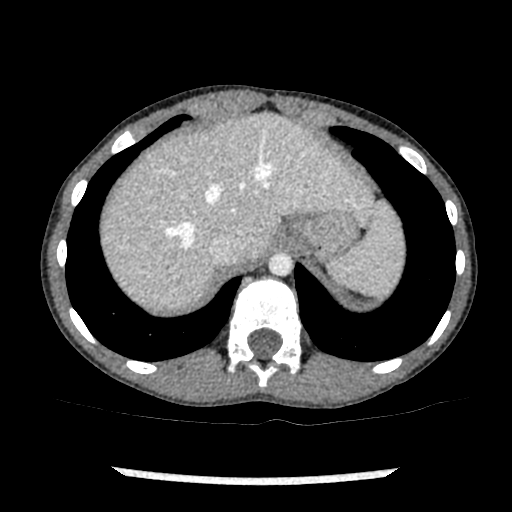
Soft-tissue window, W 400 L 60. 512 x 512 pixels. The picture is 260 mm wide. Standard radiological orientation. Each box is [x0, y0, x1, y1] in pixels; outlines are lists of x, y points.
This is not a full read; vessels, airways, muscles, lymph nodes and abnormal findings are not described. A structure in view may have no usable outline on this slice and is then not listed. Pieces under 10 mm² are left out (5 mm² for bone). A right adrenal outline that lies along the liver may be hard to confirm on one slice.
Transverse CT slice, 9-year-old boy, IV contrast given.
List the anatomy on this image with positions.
- Right lung: outline 174,117 184,118 141,149 114,179 103,198 97,214 97,239 103,263 119,291 154,318 179,318 193,314 205,308 232,279 239,282 229,314 210,341 182,355 147,361 123,355 105,345 94,336 74,308 66,283 68,231 74,211 92,177 113,156 137,144
- Liver: outline 257,113 277,114 303,127 367,186 373,197 367,225 362,227 347,210 289,213 280,220 265,250 255,259 244,257 242,243 236,236 222,235 210,245 213,271 196,302 171,311 152,310 140,305 114,278 102,244 102,221 115,189 146,154 162,143 186,132
- Spinal canal: outline 258,328 268,328 277,332 280,335 282,342 278,351 275,354 269,357 260,357 254,354 248,347 246,339 247,336 252,331
- Stomach: outline 336,211 348,212 353,216 359,228 359,236 349,248 325,261 318,259 302,240 286,228 287,221 294,215
- Left lung: outline 339,126 382,140 422,174 441,198 453,231 455,278 443,314 425,340 400,355 386,359 363,361 329,353 314,342 300,316 294,275 297,265 323,287 341,310 359,316 379,310 396,293 408,263 408,240 402,216 370,170 354,156 358,146 333,131
- Spleen: outline 379,200 386,201 399,219 403,233 404,260 392,291 385,297 375,299 336,281 328,273 326,265 362,239
- Bones: [56, 240, 66, 265]; outline 71,308 79,316 93,338 94,342 91,342 86,339 73,324 69,315 69,310; [71, 180, 86, 205]; [112, 131, 134, 152]; [126, 361, 156, 374]; outline 268,279 281,282 293,294 300,325 298,367 292,373 288,364 277,363 272,358 283,342 281,334 270,327 260,327 247,336 252,357 247,361 238,361 231,371 229,368 232,361 228,341 238,295 252,282; [250, 365, 276, 386]; [373, 358, 401, 373]; [400, 147, 426, 173]; [429, 311, 450, 344]; [446, 200, 457, 224]; [456, 250, 465, 274]
- Skin surface: outline 227,84 307,92 370,111 413,138 457,189 473,233 476,262 473,297 452,340 415,375 365,401 335,409 307,409 263,402 185,406 139,391 108,375 84,357 59,328 44,293 41,251 52,207 65,180 111,130 132,114 187,90